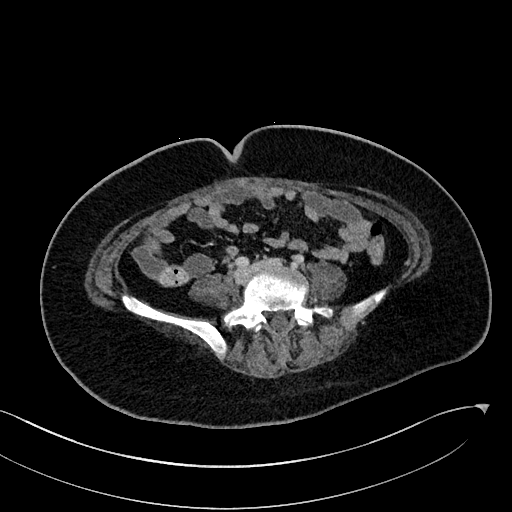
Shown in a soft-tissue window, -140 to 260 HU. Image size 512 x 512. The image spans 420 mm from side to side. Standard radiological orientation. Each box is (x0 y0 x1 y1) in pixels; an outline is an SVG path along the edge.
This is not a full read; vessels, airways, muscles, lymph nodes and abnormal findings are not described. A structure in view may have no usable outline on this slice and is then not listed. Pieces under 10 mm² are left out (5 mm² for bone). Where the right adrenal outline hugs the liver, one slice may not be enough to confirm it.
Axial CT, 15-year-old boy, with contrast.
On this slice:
- Small intestine: outline M258 183L284 186L298 194L292 201L283 194L277 195L276 206L272 209H265L257 197H251L239 204L228 203L220 217L235 222L240 227L246 221L257 223L259 230L251 233L235 234L217 227L203 229L194 221H189L186 214L182 213L167 226L174 236V242L161 246V258L168 264L154 279L143 274L131 251L142 241L146 227L157 216L186 200L213 190Z; outline M196 252H199L210 257L213 261L211 268L207 273L191 278L189 273L182 267L181 263L190 255Z; (225 245 239 258); outline M284 230H287L289 232V237L291 239L305 240L308 245L307 251L303 253L286 247H275L265 243L262 240V238L265 237H278Z; outline M304 190L316 191L331 198L344 199L357 208L366 220L371 222L369 226L370 238L366 247L359 252H350L345 264L334 259L317 257L310 252V250L318 249L326 243L340 248L343 245V240L337 229L343 227L345 223L330 215H325L314 222L304 211L302 198V191Z
- Large intestine: outline M170 264H177L188 274V279L185 283L179 286L164 287L157 281V277Z; outline M378 220L382 223V233L385 249L383 261L381 264L374 265L370 261L368 256L367 247L371 239L370 227L374 222Z
- Bones: outline M124 297L135 299L152 309L169 316L185 320L207 322L217 330L223 339L225 346L223 350L221 351L215 349L199 335L181 325L169 321L147 317L129 309L123 300Z; outline M261 275L286 281L297 288L303 287L305 291L301 305L312 311L311 320L302 325L294 316L292 308H274L272 310L265 309L261 312L265 320L258 324L259 328L257 329L254 326L246 327L241 323L231 325L225 321L228 314L243 305L245 291L250 281Z; (316 307 331 316); (358 303 364 307); (375 293 382 300)
- Skin surface: outline M274 124L316 126L364 138L418 165L450 194L475 233L489 274L491 317L483 341L463 359L429 369L318 415L289 423L212 429L139 419L100 402L60 364L44 329L40 278L46 251L58 225L74 203L97 182L153 150L194 138H207L229 148L251 131Z